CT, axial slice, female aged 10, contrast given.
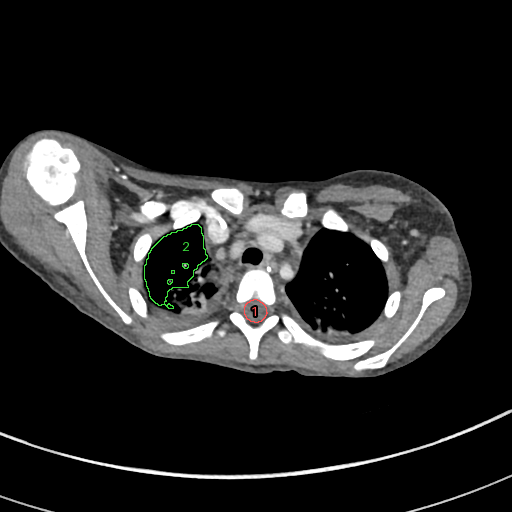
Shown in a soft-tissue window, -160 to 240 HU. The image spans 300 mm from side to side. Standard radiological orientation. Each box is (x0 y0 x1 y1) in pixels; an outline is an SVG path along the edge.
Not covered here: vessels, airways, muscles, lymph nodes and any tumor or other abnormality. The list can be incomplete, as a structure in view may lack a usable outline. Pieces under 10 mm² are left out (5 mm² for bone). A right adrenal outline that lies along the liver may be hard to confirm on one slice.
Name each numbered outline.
1: vertebral canal
2: right lung
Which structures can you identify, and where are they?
The vertebral canal is at outline M253 299L259 300L266 307L267 313L265 317L258 322L250 321L246 318L244 314L245 304Z. Right lung at outline M191 224H198L201 227L203 247L207 258L193 271V276L187 282L188 287H173L167 292L164 303L166 305L169 303L173 308H168L164 304L158 305L150 298L144 279V265L148 253L163 236Z; area 11.1 cm². Left lung: outline M322 229L351 234L366 244L381 264L387 282V296L379 314L362 329L352 331L331 323L324 324L318 315H314L310 322L300 314L286 292L300 271L310 241Z; area 24.9 cm². The esophagus is at outline M265 253L271 254L277 263L278 268L274 274H270L266 270L260 268H252L247 270L248 267L258 265L264 259Z; area 1.1 cm². Bone at outline M42 140H54L62 148L70 149L79 164V168L73 173L75 179L73 193L62 203L52 204L44 199L34 189L27 177L30 165L29 156L34 146Z; outline M79 201L83 202L86 217V240L84 253L88 265L99 284L110 299L130 318L131 320L128 323H126L122 319L118 312L100 291L90 275L67 226L63 222L57 220L55 217L58 212Z; outline M131 288L136 290L145 302V316H141L134 309L129 296V290Z; outline M145 234L149 235L151 238V243L145 254L141 259L137 261L134 258V248L139 238Z; outline M211 322H215L216 324L210 335L198 341L176 345L168 342L162 336L168 333L185 331Z; (173 210 199 228); outline M217 189L237 190L242 196L241 211L239 213H234L215 201L212 197V193Z; (219 331 224 335); outline M234 312L240 314L246 324L253 329L259 328L270 316L275 315L278 318L276 323L265 331L260 337L257 347V354L253 359L250 357V344L248 339L230 318V315Z; outline M252 270H261L269 276L272 283L273 294L275 297L272 303H265L258 297V294L255 291L249 299L243 302H239L237 300L236 296L238 293L240 283L244 276Z; outline M285 316L292 319L304 332L314 340L325 345L337 346L369 340H371L373 344L365 352L351 359H333L326 356L320 346L298 342L293 336L288 342H284L280 338L279 333L289 332L284 323L283 318Z; outline M293 193H302L305 195L307 210L305 215L303 216L288 217L282 213L284 203Z; outline M328 211H332L338 216L345 223L347 228L343 230L325 226L323 223V219L324 215Z; outline M431 288H441L444 291L443 296L434 300L427 306L415 327L391 353L384 365L381 367H364L357 369L355 365L358 362L386 352L391 349L402 338L420 313L424 294Z; (371 240 387 260); (385 292 400 317). Body surface (skin): outline M41 130L69 132L145 166L182 174L274 182L319 180L352 171L378 170L407 178L435 196L451 216L469 265L471 290L467 306L458 321L425 353L397 369L369 377H330L290 371L256 373L149 353L80 311L1 247V160L22 139Z.